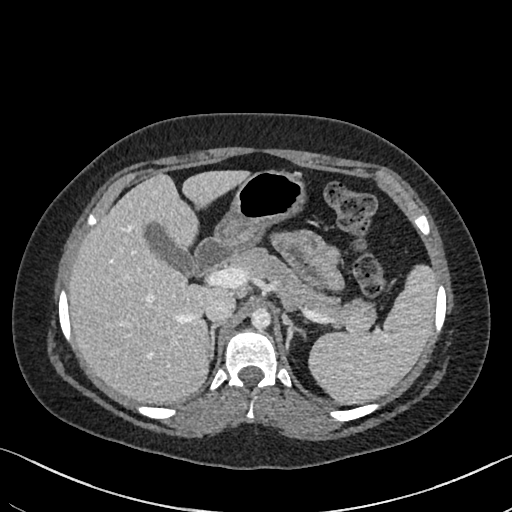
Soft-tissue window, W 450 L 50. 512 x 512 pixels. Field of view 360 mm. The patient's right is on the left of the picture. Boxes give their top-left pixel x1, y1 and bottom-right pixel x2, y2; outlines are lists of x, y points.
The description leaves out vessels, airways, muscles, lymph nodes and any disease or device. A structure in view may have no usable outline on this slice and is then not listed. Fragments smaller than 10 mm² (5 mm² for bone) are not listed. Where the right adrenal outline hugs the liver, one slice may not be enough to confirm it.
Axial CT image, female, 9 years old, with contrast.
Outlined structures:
- Liver: outline [160, 174, 173, 181, 178, 196, 195, 214, 199, 231, 190, 247, 186, 248, 173, 238, 161, 221, 149, 219, 141, 230, 144, 244, 157, 262, 177, 272, 188, 284, 220, 288, 229, 295, 210, 298, 203, 308, 208, 367, 202, 386, 186, 397, 149, 402, 117, 391, 88, 364, 74, 332, 69, 286, 76, 256, 87, 234, 128, 192]; outline [234, 170, 244, 170, 249, 174, 239, 184, 221, 194, 209, 205, 202, 209, 196, 209, 194, 202, 182, 191, 182, 185, 185, 180, 194, 175, 208, 171]
- Gallbladder: outline [150, 221, 156, 221, 160, 223, 172, 240, 179, 247, 190, 253, 194, 262, 192, 276, 188, 277, 184, 275, 171, 266, 160, 262, 154, 256, 144, 238, 144, 226, 147, 222]
- Duodenum: outline [213, 236, 232, 243, 236, 247, 236, 253, 231, 258, 219, 264, 203, 275, 197, 276, 195, 275, 194, 251, 197, 245, 202, 240]
- Pancreas: outline [255, 247, 261, 247, 271, 256, 278, 258, 308, 287, 340, 298, 342, 306, 355, 298, 373, 301, 377, 308, 374, 323, 364, 331, 352, 332, 335, 317, 317, 313, 305, 305, 287, 311, 273, 287, 242, 268, 218, 269, 208, 276, 208, 282, 204, 280, 204, 277, 215, 268]; x1=235 y1=285 x2=251 y2=298
- Right adrenal: x1=210 y1=324 x2=218 y2=360
- Stomach: outline [259, 172, 279, 172, 298, 179, 305, 187, 305, 204, 298, 214, 269, 225, 255, 245, 240, 251, 235, 243, 216, 235, 214, 230, 230, 210, 240, 187]
- Vertebral canal: outline [248, 366, 257, 367, 263, 373, 261, 379, 257, 383, 252, 385, 245, 385, 242, 380, 238, 377, 239, 371]
- Small bowel: outline [300, 229, 315, 233, 339, 250, 340, 260, 336, 267, 344, 280, 344, 289, 323, 290, 307, 284, 270, 241, 271, 233]
- Left adrenal: outline [290, 325, 305, 330, 306, 342, 303, 341, 304, 337, 299, 332, 294, 331, 292, 333, 292, 337, 290, 340, 289, 351, 287, 351, 285, 343, 287, 339, 287, 330]
- Spleen: outline [417, 264, 428, 266, 436, 282, 433, 324, 418, 358, 394, 388, 376, 399, 346, 403, 333, 398, 310, 370, 309, 357, 313, 346, 328, 333, 383, 332, 384, 322, 405, 288, 406, 277]
- Large bowel: outline [333, 180, 342, 182, 350, 191, 370, 193, 377, 199, 377, 210, 366, 234, 367, 245, 379, 261, 385, 278, 385, 285, 375, 298, 366, 297, 354, 278, 353, 263, 358, 256, 350, 248, 354, 237, 336, 225, 336, 213, 323, 197, 325, 186]
- Bone: outline [62, 292, 66, 296, 68, 306, 68, 317, 70, 322, 69, 338, 67, 338, 64, 334, 60, 324, 59, 300]; x1=88 y1=215 x2=95 y2=224; outline [141, 407, 166, 408, 174, 410, 174, 413, 165, 418, 150, 417, 139, 410, 139, 408]; x1=211 y1=369 x2=226 y2=389; outline [245, 332, 260, 334, 266, 337, 272, 345, 276, 363, 273, 384, 259, 387, 258, 384, 263, 379, 264, 372, 258, 366, 251, 364, 242, 367, 237, 373, 242, 385, 229, 384, 231, 377, 226, 366, 228, 344, 234, 336]; x1=247 y1=406 x2=253 y2=417; x1=278 y1=369 x2=290 y2=385; outline [370, 404, 375, 404, 377, 406, 369, 413, 353, 419, 342, 421, 336, 419, 331, 415, 331, 412, 333, 411, 352, 410]; x1=415 y1=216 x2=429 y2=233; outline [440, 286, 443, 288, 445, 292, 446, 307, 443, 322, 440, 328, 437, 329, 435, 321, 435, 309, 437, 293]
- Body surface (skin): outline [222, 112, 320, 116, 364, 128, 412, 158, 457, 210, 475, 245, 485, 278, 489, 339, 481, 369, 468, 393, 449, 415, 425, 433, 391, 447, 320, 465, 295, 469, 231, 469, 150, 453, 84, 433, 52, 414, 28, 386, 14, 349, 12, 306, 24, 251, 46, 209, 80, 171, 125, 136, 170, 118]